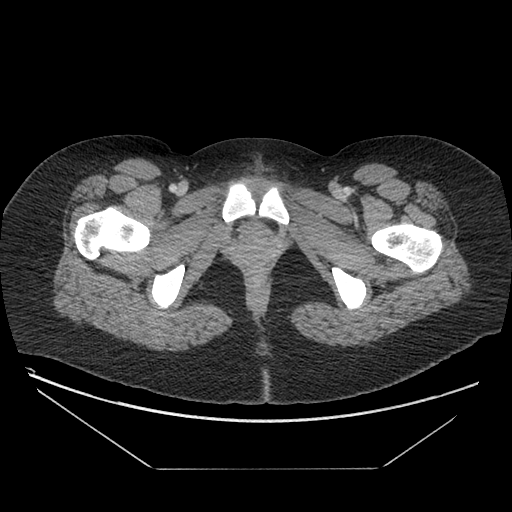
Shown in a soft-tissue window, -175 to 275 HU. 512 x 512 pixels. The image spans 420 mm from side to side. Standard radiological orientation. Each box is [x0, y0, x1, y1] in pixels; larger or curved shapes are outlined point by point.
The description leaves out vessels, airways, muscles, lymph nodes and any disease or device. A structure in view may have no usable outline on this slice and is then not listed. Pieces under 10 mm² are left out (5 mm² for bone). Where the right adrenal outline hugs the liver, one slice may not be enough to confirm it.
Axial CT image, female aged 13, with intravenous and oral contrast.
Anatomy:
- Urinary bladder: [236, 219, 272, 242]
- Rectum: [247, 269, 269, 308]
- Right proximal femur: outline 108,208 112,208 144,225 149,231 149,241 144,247 133,251 122,251 100,244 97,247 99,254 95,258 90,259 83,255 76,245 75,234 79,219
- Left proximal femur: [372, 225, 441, 272]
- Other bones: [151, 265, 184, 308]; [222, 183, 255, 222]; outline 272,188 275,188 277,190 283,206 288,214 289,220 286,224 279,222 271,217 261,216 259,214 259,208 263,197; outline 334,267 339,268 345,273 354,278 360,279 363,282 366,288 366,294 358,307 350,309 340,297 332,274 332,268
- Skin surface: outline 116,134 150,136 182,154 234,138 273,138 320,154 333,154 361,140 402,134 428,136 460,148 495,173 509,216 510,290 498,330 398,385 343,401 319,404 256,406 196,403 105,381 50,359 26,355 14,338 1,290 0,240 4,210 27,176 50,155 83,140